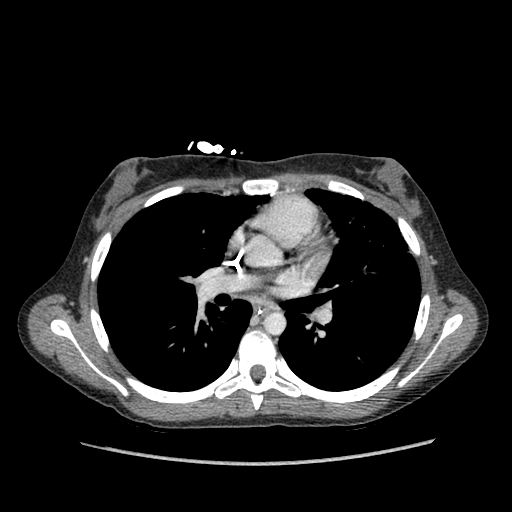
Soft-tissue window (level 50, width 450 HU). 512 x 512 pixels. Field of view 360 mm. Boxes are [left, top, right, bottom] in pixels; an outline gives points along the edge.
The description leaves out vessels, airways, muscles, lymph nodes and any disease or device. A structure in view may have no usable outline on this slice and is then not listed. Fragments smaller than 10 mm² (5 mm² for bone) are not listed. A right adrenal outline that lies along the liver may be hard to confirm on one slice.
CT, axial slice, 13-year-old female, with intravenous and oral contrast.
Outlined structures:
Right breast: outline 176,155 204,156 210,160 211,170 203,175 181,176 162,181 118,204 97,234 86,235 82,231 81,221 88,204 118,164 137,157 156,158. Right lung: outline 199,192 266,198 231,233 218,265 196,276 180,277 195,290 195,331 200,322 208,322 206,308 220,294 248,302 251,315 235,353 218,377 197,389 170,391 140,380 116,355 100,315 98,278 112,242 134,215 166,198. Heart at outline 286,194 307,197 327,216 333,233 331,256 319,280 306,292 286,299 256,295 240,286 228,271 225,261 228,242 249,217 270,201. Spinal canal: [250, 365, 265, 379]. Esophagus: [254, 305, 268, 317]. Left lung: outline 312,189 351,196 386,214 397,226 419,274 419,303 405,346 379,375 350,389 322,389 305,381 291,369 279,346 288,324 282,304 296,298 324,294 340,285 319,285 340,236 330,216 306,194 with a hole 328,299 332,301 334,315 326,325 326,336 314,344 312,331 304,327 308,321 304,313. Left breast: outline 321,153 392,158 406,170 426,197 432,209 432,220 426,225 421,224 401,204 385,193 322,168 316,161 316,157. Bones at outline 55,319 61,319 68,325 79,348 87,358 101,373 115,380 124,387 127,392 126,395 124,395 116,386 100,375 85,360 81,352 69,338 65,336 60,336 51,330 50,324; outline 92,310 99,316 107,336 108,341 106,350 99,344 95,336 90,317 90,313; outline 106,234 108,234 110,237 109,248 99,271 96,276 92,279 91,264 93,256 98,244; outline 254,331 265,334 271,341 275,360 283,359 298,378 326,392 354,390 397,370 381,389 361,400 330,402 305,394 288,395 271,387 257,393 262,396 257,409 251,398 255,392 245,388 238,388 222,398 213,393 193,402 168,403 147,398 128,381 132,379 166,392 201,390 219,378 233,360 240,360 242,339 with a hole 254,364 261,364 266,373 258,386 253,384 249,375; outline 178,186 181,188 181,191 178,193 164,197 149,205 145,204 147,200 157,193 168,188; [243, 179, 277, 194]; outline 331,181 339,182 350,186 360,192 363,197 360,198 348,193 330,189 328,185; outline 424,361 425,362 416,373 403,385 398,385 401,380 418,368; outline 400,219 402,219 415,234 420,248 419,253 413,251 406,241 399,226; [415, 296, 430, 338]; outline 456,314 460,314 462,316 461,323 451,333 441,340 431,355 426,359 440,339 444,324 449,318. Skin surface: outline 187,152 255,161 322,152 392,157 408,172 430,202 457,262 485,304 487,329 481,344 467,360 423,396 385,417 360,425 164,429 127,419 84,395 27,351 18,332 20,310 28,297 60,267 88,203 118,164 135,157.